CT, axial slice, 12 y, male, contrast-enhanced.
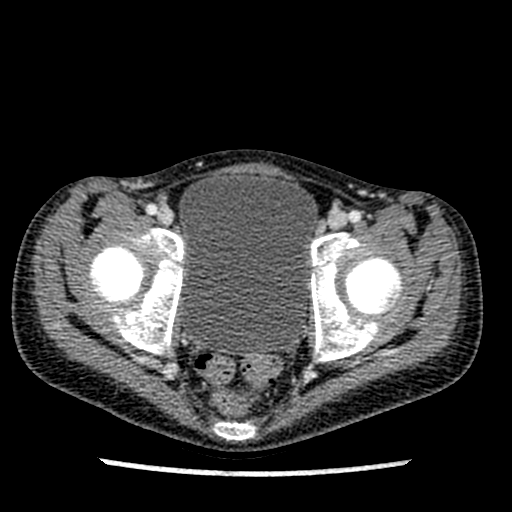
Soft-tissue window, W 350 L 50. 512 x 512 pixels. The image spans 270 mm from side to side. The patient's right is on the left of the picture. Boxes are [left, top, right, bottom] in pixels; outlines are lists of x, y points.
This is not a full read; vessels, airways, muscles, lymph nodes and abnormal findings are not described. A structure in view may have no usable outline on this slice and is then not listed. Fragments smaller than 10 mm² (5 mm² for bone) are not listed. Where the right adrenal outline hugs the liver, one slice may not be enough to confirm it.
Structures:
The right femoral head is at outline 109,247 126,248 136,257 142,267 142,280 139,289 132,296 123,300 111,301 101,297 91,282 90,269 93,259 100,251. The urinary bladder is at outline 234,174 266,176 289,182 306,191 316,205 315,225 308,244 305,322 293,342 272,351 252,354 217,351 196,342 181,322 186,263 186,239 180,217 182,196 199,180. The large intestine is at outline 195,349 214,352 232,358 235,362 236,367 231,380 216,386 208,383 203,379 192,364 192,352; outline 268,354 281,356 283,359 283,368 279,376 271,385 262,390 256,390 250,386 244,379 241,371 241,361 243,358 248,356. The rectum is at outline 216,387 235,387 242,388 251,392 255,397 253,405 249,412 236,418 227,418 222,416 214,408 210,400 210,392 212,389. Left femoral head at outline 367,258 378,258 390,262 401,276 399,297 394,305 384,313 360,311 351,304 348,298 345,285 346,276 355,264. The other bones are at outline 164,259 181,268 182,285 172,323 169,349 162,353 154,353 128,341 121,334 118,326 125,321 126,313 135,311 137,308 134,306 143,302 142,300 152,288 154,278 160,269 159,264; outline 155,228 168,230 176,234 181,239 183,245 183,254 181,260 173,259 166,251 158,245 157,241 151,233 152,229; outline 218,422 228,422 231,424 247,424 253,427 253,434 243,439 226,438 222,435 217,434 214,431 214,426; outline 341,232 348,238 356,240 358,244 347,248 346,242 340,251 341,254 334,261 335,293 349,316 349,323 356,330 362,330 365,324 374,323 376,331 358,351 324,361 319,359 315,347 316,330 311,291 314,268 311,245 314,240. The skin surface is at outline 233,149 289,154 374,184 432,194 452,206 473,236 483,296 479,346 463,375 441,391 419,401 312,439 251,454 209,451 158,435 66,395 36,376 23,360 14,338 11,293 22,238 40,207 56,191 76,180 92,176 136,176 202,154.